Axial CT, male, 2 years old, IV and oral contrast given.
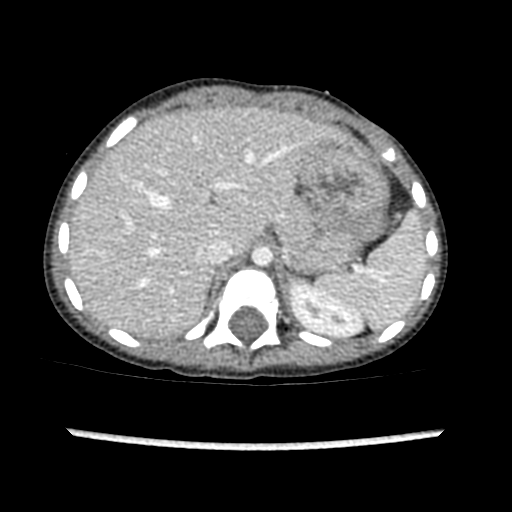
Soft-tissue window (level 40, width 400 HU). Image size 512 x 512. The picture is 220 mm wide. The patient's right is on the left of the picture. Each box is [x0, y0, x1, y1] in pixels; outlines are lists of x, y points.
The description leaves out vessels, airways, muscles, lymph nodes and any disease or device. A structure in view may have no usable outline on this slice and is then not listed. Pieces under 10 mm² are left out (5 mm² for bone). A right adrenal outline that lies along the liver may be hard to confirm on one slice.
Outlined structures:
Liver: outline 208,107 291,112 337,128 347,133 349,138 307,139 282,153 292,172 292,185 285,202 243,253 216,270 201,316 190,330 173,337 150,338 109,325 88,307 72,268 70,230 78,200 101,161 139,126 163,114. Vertebral canal: [232, 310, 263, 341]. Pancreas: outline 292,195 295,195 309,211 314,228 356,241 360,245 359,255 332,271 305,273 295,271 288,260 286,239 276,222. Stomach: outline 313,140 342,141 359,147 383,171 389,189 387,203 342,229 317,227 310,209 293,190 294,170 285,157 289,149. Left kidney: outline 295,282 325,290 353,306 364,318 363,329 352,335 338,338 322,335 306,328 295,317 290,305 290,288. The spleen is at outline 413,209 419,214 424,245 421,286 399,319 375,330 358,308 317,286 316,280 325,274 336,273 351,263 365,265 372,251 399,228. The small bowel is at outline 385,207 388,209 385,228 381,235 377,238 369,241 364,241 337,233 356,224. The bone is at [58, 222, 69, 253]; [65, 278, 82, 309]; [71, 172, 86, 199]; [107, 117, 136, 146]; [109, 329, 139, 346]; outline 211,312 212,315 207,321 203,333 199,337 187,339 186,334 202,320 207,318; outline 252,271 265,276 273,286 274,298 277,301 275,334 279,342 264,344 257,348 251,347 268,329 269,324 265,316 256,307 245,304 232,313 227,323 229,330 241,345 224,342 207,347 204,340 218,323 219,303 228,281 238,272; [299, 331, 330, 346]; [378, 321, 404, 342]; [384, 150, 393, 159]; [412, 182, 425, 207]; [421, 273, 434, 299]; [425, 231, 437, 255]. The body surface (skin) is at outline 195,78 226,78 321,90 380,126 408,152 438,204 446,235 447,265 443,287 433,311 402,346 367,365 325,375 243,380 203,378 145,369 121,361 89,343 62,318 46,286 43,258 48,221 66,175 92,139 125,108 156,90.